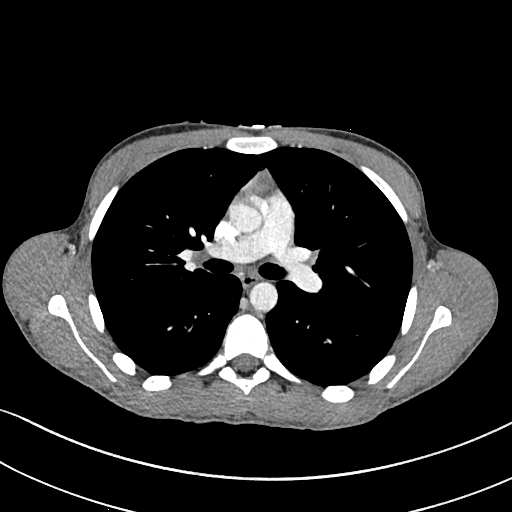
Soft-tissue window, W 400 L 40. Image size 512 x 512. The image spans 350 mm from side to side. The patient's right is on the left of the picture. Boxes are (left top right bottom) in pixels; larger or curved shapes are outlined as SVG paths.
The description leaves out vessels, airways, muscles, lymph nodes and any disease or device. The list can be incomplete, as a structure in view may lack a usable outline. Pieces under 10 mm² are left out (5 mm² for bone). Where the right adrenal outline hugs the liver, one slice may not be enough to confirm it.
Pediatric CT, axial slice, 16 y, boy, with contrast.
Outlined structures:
- Right lung: outline M189 148H222L238 154H252L257 169L233 194L213 230V236L209 239L202 233L199 248L186 246L174 254L183 261L188 272L198 269L208 272L204 264L209 260L228 262L232 266L229 273L241 285L237 310L225 327L219 347L207 361L194 369L162 375L151 373L126 354L108 330L92 278V247L98 229L121 188L153 162Z with a hole M190 225L196 231L195 238L187 233Z
- Spinal canal: outline M245 353L252 356L254 366L251 370L239 371L236 369L234 365V360L238 355Z
- Thymus: outline M265 168L267 169L275 185L268 181L262 180L255 183L248 190H240L260 171Z
- Esophagus: outline M245 273L254 274L261 278V280L254 284L247 292H244L241 280V275Z
- Left lung: outline M283 147L322 150L355 167L389 201L409 240L411 281L395 338L387 352L366 373L347 383L318 385L292 372L278 358L266 328V316L278 302V290L276 279L261 275L263 264H276L284 270V280L309 294H316L323 285L313 269L320 250L295 242L296 215L292 205L270 171L266 167H258L261 154Z with a hole M346 265L355 272L354 275L345 269Z
- Skeleton: outline M55 295H60L64 299L67 310L80 339L88 350L102 363L108 372L115 378V381H112L85 352L78 343L69 323L63 317L54 315L49 312L48 303L50 299Z; outline M90 295L94 296L98 303L103 319L102 331H100L93 322L88 302Z; outline M115 187L117 189L103 214L94 235L90 238L89 229L94 214L106 195Z; outline M116 353H121L127 356L133 362V374L126 373L119 368L113 360V356Z; outline M151 376H167L170 385L166 389L162 390H147L143 386V384Z; outline M245 314L257 319L263 328L267 343V349L264 355L273 354L282 366L299 381L284 377L270 369L261 357L247 352H242L227 359L223 365L215 367L208 373H200L218 356L224 354L225 339L230 325L236 318Z; outline M225 367L231 368L238 379L251 380L253 378V375L260 368H265L269 374L265 380L253 386L246 394L237 385L220 376V372Z; outline M236 137H268L271 138L276 145L275 147L260 153H245L231 149L227 146L229 140Z; outline M329 386H345L352 391L353 395L344 402L329 401L322 395L323 392Z; outline M363 167L371 170L378 175L391 188L403 206L406 214L405 220L402 218L382 190L364 172L362 169Z; outline M392 355L395 359L388 371L375 383H369L370 373L372 369L385 357Z; outline M439 306H443L449 310L451 314L450 324L435 329L427 337L421 351L412 364L391 387H388L387 385L412 360L420 347L424 336L434 318L435 311Z; outline M414 287L416 290V307L411 324L407 331L403 333L402 323L404 311L408 295L412 288Z
- Outer skin contour: outline M178 122L342 130L369 138L392 151L417 178L427 222L435 237L475 258L490 274L497 293V310L485 336L469 356L434 387L359 425L322 431L255 423H197L145 417L112 403L52 366L30 345L10 312L1 295V271L22 243L39 234L64 228L77 217L96 166L113 147L143 130Z